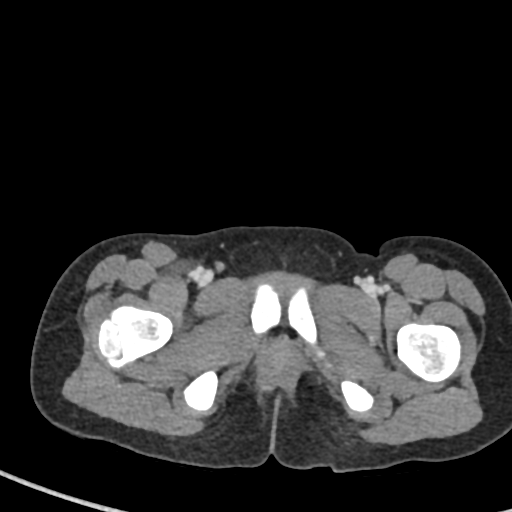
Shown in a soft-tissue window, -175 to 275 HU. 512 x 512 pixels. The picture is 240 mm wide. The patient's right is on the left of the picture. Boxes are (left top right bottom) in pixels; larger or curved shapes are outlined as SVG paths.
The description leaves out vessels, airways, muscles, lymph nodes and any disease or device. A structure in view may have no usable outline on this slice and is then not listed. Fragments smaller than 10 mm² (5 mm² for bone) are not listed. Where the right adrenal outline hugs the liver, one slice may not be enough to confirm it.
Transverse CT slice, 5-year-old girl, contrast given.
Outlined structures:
[{"structure": "upper right femur", "location": ["outline M120 306L153 311L167 317L172 323V334L161 347L116 367L110 365L104 358L99 340L104 320Z"]},
{"structure": "upper left femur", "location": ["outline M409 323L446 326L455 333L460 343V353L455 368L448 377L441 381L424 379L407 367L398 356V331Z"]},
{"structure": "remaining bones", "location": ["(184 371 217 410)", "(251 284 280 333)", "(288 288 316 343)", "(341 381 373 411)"]},
{"structure": "body surface (skin)", "location": ["outline M236 226L319 228L363 249H372L403 236H432L453 241L476 254L510 290V434L454 462L408 463L353 472L296 469L275 463L203 470L145 459L115 445L76 437L50 423L32 394L30 362L42 312L68 266L93 245L123 234H193Z"]}]